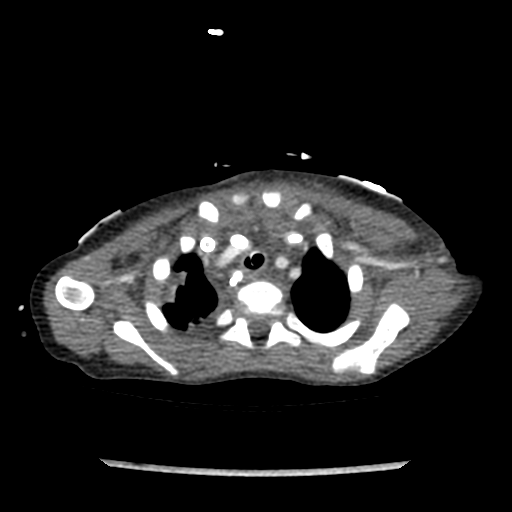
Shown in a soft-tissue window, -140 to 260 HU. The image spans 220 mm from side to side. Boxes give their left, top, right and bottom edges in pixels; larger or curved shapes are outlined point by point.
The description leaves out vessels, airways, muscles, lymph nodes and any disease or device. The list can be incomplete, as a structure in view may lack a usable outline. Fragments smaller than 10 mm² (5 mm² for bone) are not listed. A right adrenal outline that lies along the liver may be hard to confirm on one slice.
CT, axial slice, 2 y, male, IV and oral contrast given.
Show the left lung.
Outline (311, 250) (317, 250) (333, 264) (347, 285) (349, 301) (345, 317) (328, 331) (317, 331) (304, 323) (296, 313) (292, 300) (292, 288) (302, 275) (304, 259).
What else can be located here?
Spinal canal: left=248, top=316, right=269, bottom=340
Right lung: outline (190, 255) (193, 255) (199, 261) (201, 273) (215, 293) (215, 305) (204, 314) (193, 315) (185, 325) (178, 326) (169, 320) (165, 309) (168, 305) (176, 302) (179, 289) (186, 286) (188, 272) (185, 269) (177, 269) (176, 267) (184, 256)
Esophagus: left=229, top=268, right=244, bottom=288
Bones: left=55, top=276, right=94, bottom=310; outline (119, 321) (129, 322) (136, 329) (148, 347) (156, 355) (170, 364) (176, 371) (176, 373) (173, 374) (157, 362) (140, 346) (121, 338) (114, 331) (114, 324); left=146, top=302, right=166, bottom=330; left=153, top=259, right=169, bottom=280; left=180, top=236, right=194, bottom=251; left=199, top=202, right=218, bottom=222; left=218, top=310, right=231, bottom=324; left=222, top=318, right=251, bottom=347; left=238, top=281, right=281, bottom=313; left=262, top=193, right=280, bottom=206; left=267, top=322, right=299, bottom=346; outline (290, 314) (309, 330) (318, 334) (327, 334) (333, 332) (350, 322) (356, 320) (359, 322) (359, 324) (353, 333) (344, 342) (335, 346) (327, 346) (318, 342) (311, 341) (298, 331) (290, 327) (287, 322) (287, 318); left=294, top=204, right=309, bottom=219; left=316, top=233, right=332, bottom=257; outline (392, 304) (399, 306) (407, 314) (409, 319) (407, 324) (397, 332) (393, 341) (380, 352) (376, 358) (373, 371) (364, 373) (360, 370) (359, 366) (349, 366) (341, 370) (335, 370) (333, 367) (334, 359) (345, 351) (361, 346) (366, 342) (374, 334) (379, 321); left=348, top=265, right=363, bottom=291
Skin surface: outline (267, 168) (357, 178) (396, 196) (439, 235) (457, 261) (477, 281) (479, 295) (469, 316) (428, 353) (378, 381) (359, 387) (316, 387) (268, 378) (209, 385) (102, 381) (57, 359) (46, 349) (34, 322) (30, 292) (36, 277) (49, 262) (72, 250) (109, 214) (173, 190)